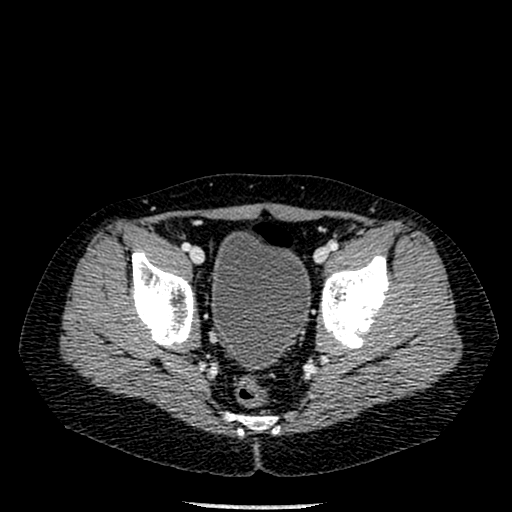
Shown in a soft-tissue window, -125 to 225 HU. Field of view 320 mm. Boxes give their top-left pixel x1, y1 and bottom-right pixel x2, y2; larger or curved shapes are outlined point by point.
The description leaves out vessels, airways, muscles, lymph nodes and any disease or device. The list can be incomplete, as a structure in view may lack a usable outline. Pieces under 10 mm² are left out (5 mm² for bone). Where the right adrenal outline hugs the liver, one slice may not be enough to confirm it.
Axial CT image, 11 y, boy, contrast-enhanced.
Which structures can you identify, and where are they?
| Structure | Location |
|---|---|
| Large intestine | x1=252 y1=222 x2=294 y2=247; about 2.9 cm² on this slice |
| Urinary bladder | outline [236, 232, 294, 254, 303, 264, 309, 281, 309, 304, 299, 334, 275, 361, 262, 368, 240, 364, 222, 341, 214, 322, 211, 300, 214, 267, 222, 243]; about 40.3 cm² on this slice |
| Rectum | x1=234 y1=375 x2=267 y2=409; about 3.6 cm² on this slice |
| Skeleton | outline [136, 252, 142, 252, 153, 266, 181, 278, 189, 286, 193, 310, 188, 335, 183, 341, 174, 341, 169, 345, 158, 343, 152, 338, 151, 329, 139, 316, 134, 301, 132, 266, 132, 255]; outline [227, 413, 260, 418, 272, 416, 276, 419, 268, 428, 260, 427, 258, 429, 253, 429, 238, 419, 228, 420, 226, 417]; x1=239 y1=430 x2=243 y2=434; x1=273 y1=427 x2=279 y2=433; outline [376, 256, 385, 260, 388, 282, 387, 289, 383, 293, 385, 298, 382, 304, 366, 318, 372, 320, 368, 329, 364, 332, 358, 329, 354, 333, 363, 341, 359, 347, 352, 348, 337, 339, 326, 326, 322, 314, 323, 291, 327, 280, 335, 272, 361, 269] |
| Outer skin contour | outline [221, 173, 306, 174, 338, 180, 411, 208, 435, 224, 457, 245, 483, 287, 493, 312, 497, 335, 474, 388, 451, 420, 433, 438, 387, 457, 331, 473, 303, 477, 264, 474, 222, 477, 182, 471, 134, 457, 73, 431, 56, 415, 34, 383, 20, 352, 20, 334, 28, 306, 55, 251, 82, 221, 109, 204] |